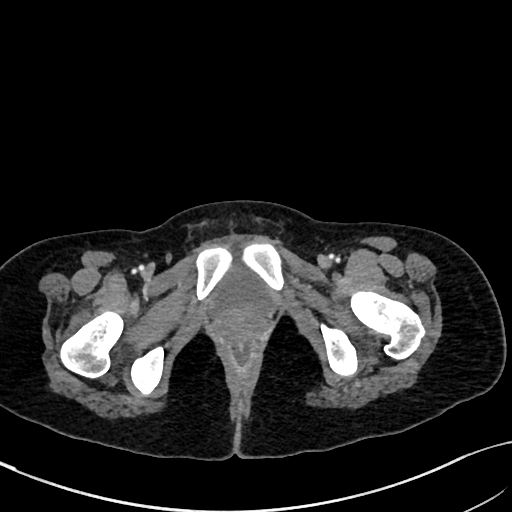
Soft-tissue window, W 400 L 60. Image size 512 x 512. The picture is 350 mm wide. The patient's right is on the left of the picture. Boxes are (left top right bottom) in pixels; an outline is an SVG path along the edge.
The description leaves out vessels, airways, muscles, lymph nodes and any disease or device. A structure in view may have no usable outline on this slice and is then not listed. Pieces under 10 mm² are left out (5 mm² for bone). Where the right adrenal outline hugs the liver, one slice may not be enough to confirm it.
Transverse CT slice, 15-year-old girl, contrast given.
Anatomy:
[{"structure": "bladder", "location": ["outline M233 265L246 267L263 281L271 295L275 309L274 313L264 316L210 317L207 310L208 301L219 281Z"], "area": "area 12.4 cm²"},
{"structure": "rectum", "location": ["outline M240 335L257 336V346L254 355L249 367L244 372L239 371L234 366L228 349V339Z"], "area": "area 4.0 cm²"},
{"structure": "upper right femur", "location": ["outline M105 312H114L123 321V329L108 351L110 361L108 369L102 375L93 378L70 370L62 362L60 355L62 345L81 327Z"], "area": "area 12.6 cm²"},
{"structure": "upper left femur", "location": ["outline M362 291L373 292L399 301L417 315L424 328V334L411 355L403 359H395L388 355L383 347L391 342V336L366 325L356 317L351 309L350 301L355 293Z"], "area": "area 13.6 cm²"},
{"structure": "remaining bones", "location": ["outline M158 347H160L163 350L162 373L155 387L149 393L144 394L135 386L132 381L131 368L133 363L138 358L143 357L148 352Z", "outline M212 248L225 249L231 256V260L227 269L210 291L202 299H199L196 292L198 281V267L196 261L201 252Z", "outline M252 244H269L277 252L280 260V270L283 279V285L280 289H275L271 287L244 260V250Z", "outline M322 324L330 329H337L342 331L355 349L357 367L353 373L348 375H342L335 372L330 367L325 342L320 327Z"]},
{"structure": "body surface (skin)", "location": ["outline M230 200L280 204L326 222H385L414 226L456 243L479 266L499 306L507 357L497 381L484 393L400 433L370 437L326 451L263 459L230 457L208 461L184 456L142 455L67 437L0 407V265L3 262L47 238L96 230H144L189 208Z"]}]